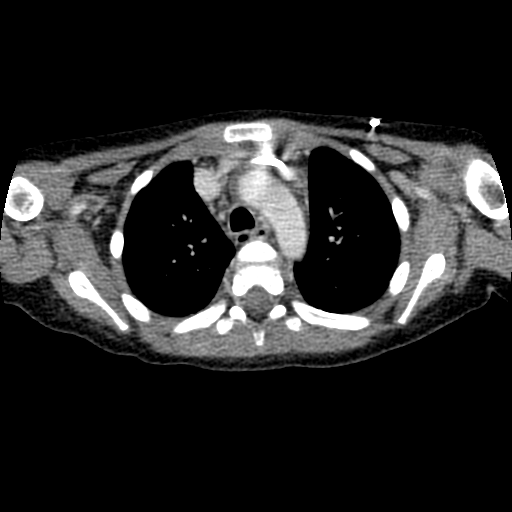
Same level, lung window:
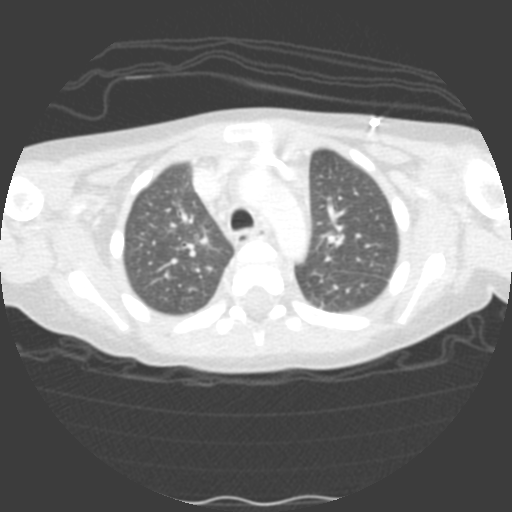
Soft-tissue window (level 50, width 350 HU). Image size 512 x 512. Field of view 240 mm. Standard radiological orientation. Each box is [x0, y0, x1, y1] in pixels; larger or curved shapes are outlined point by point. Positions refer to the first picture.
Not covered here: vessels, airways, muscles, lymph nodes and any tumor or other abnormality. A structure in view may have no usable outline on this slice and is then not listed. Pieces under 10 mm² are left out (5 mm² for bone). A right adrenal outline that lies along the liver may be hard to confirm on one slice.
Axial CT, 5 y, boy, with intravenous and oral contrast.
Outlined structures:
Right lung: outline 175,164 189,166 193,190 233,249 209,300 198,309 181,314 163,313 147,305 132,288 124,265 124,232 134,200 164,170
Esophagus: [232, 226, 271, 246]
Spinal canal: [244, 287, 271, 319]
Left lung: outline 321,147 338,152 376,181 389,202 399,234 397,262 386,288 368,305 348,312 327,311 312,305 302,295 294,274 295,265 306,253 310,236 309,159 312,152
Bones: [4, 176, 43, 220]; outline 75,271 80,271 87,278 98,295 127,326 125,329 121,329 114,319 100,305 86,297 79,296 72,289 69,284 70,283 68,278 69,275; [110, 231, 123, 257]; [122, 294, 148, 321]; [131, 170, 152, 192]; outline 222,304 224,306 223,311 209,325 205,327 194,328 185,332 175,331 175,328 184,320 213,306 215,307; [216, 306, 245, 333]; [224, 122, 272, 143]; [232, 265, 283, 295]; [238, 241, 275, 261]; [253, 332, 263, 345]; [270, 305, 285, 318]; [286, 318, 300, 330]; outline 295,302 305,304 324,312 365,318 368,322 365,326 359,329 340,329 328,327 318,323 310,323 302,318 296,311 294,307; [350, 150, 373, 169]; [390, 262, 409, 294]; [392, 198, 408, 230]; outline 438,253 440,253 445,260 443,271 438,277 434,278 425,285 419,293 405,320 402,323 400,322 398,320 407,308 414,294 426,261 430,256; [465, 160, 507, 219]
Skin surface: outline 240,109 362,115 452,125 475,133 492,159 510,206 510,292 417,341 364,361 335,367 262,371 215,371 154,364 111,353 41,324 1,296 1,205 16,167 28,150 57,140